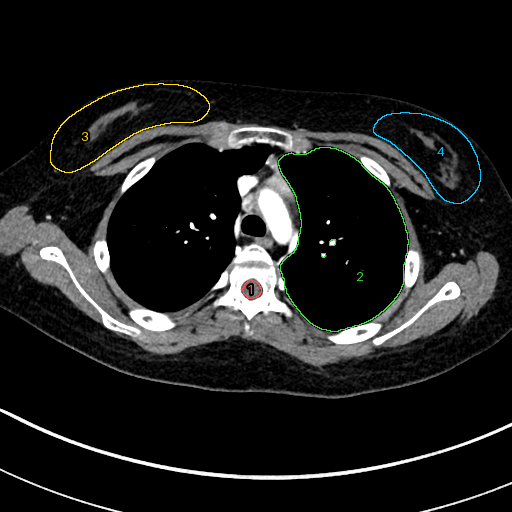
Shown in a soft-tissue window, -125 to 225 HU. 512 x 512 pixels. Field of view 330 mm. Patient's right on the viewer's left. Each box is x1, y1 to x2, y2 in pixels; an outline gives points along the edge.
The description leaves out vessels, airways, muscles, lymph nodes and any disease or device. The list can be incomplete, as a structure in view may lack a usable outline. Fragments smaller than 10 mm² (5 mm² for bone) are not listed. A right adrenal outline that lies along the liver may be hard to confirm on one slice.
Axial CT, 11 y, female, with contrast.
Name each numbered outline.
1: spinal canal
2: left lung
3: right breast
4: left breast
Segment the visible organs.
Right breast: outline [158, 83, 178, 84, 196, 90, 209, 103, 207, 113, 197, 121, 171, 122, 143, 129, 72, 172, 61, 171, 51, 164, 52, 139, 69, 116, 117, 90]
Right lung: outline [187, 144, 202, 144, 220, 153, 256, 148, 265, 154, 265, 160, 257, 170, 243, 173, 235, 179, 239, 210, 232, 226, 233, 256, 217, 280, 188, 305, 159, 311, 130, 296, 116, 279, 110, 264, 108, 225, 120, 199, 158, 161] with a hole [191, 221, 198, 228, 198, 232, 189, 228]
Spinal canal: outline [249, 280, 256, 281, 261, 288, 260, 294, 253, 298, 248, 298, 243, 293, 242, 290, 244, 284]
Esophagus: x1=256 y1=237 x2=272 y2=248
Left lung: outline [319, 147, 336, 148, 349, 154, 387, 187, 399, 208, 408, 239, 403, 284, 394, 300, 372, 319, 338, 331, 321, 329, 300, 313, 286, 293, 280, 271, 282, 261, 296, 248, 301, 220, 296, 197, 280, 171, 278, 160, 291, 152, 305, 154]
Left breast: outline [400, 112, 433, 116, 451, 124, 467, 138, 477, 156, 480, 169, 479, 185, 467, 200, 461, 203, 444, 200, 425, 174, 406, 155, 373, 132, 374, 124, 382, 116]
Bones: outline [50, 246, 56, 247, 61, 251, 73, 276, 80, 287, 100, 308, 113, 319, 127, 326, 136, 328, 139, 332, 131, 336, 124, 332, 116, 331, 114, 329, 107, 327, 104, 324, 102, 315, 98, 309, 82, 294, 72, 279, 70, 273, 60, 263, 53, 260, 44, 259, 40, 255, 40, 250, 42, 248]; outline [99, 241, 105, 242, 109, 256, 108, 265, 103, 271, 98, 267, 94, 256, 94, 247, 96, 243]; outline [151, 158, 154, 161, 150, 168, 136, 181, 124, 190, 122, 190, 124, 181, 129, 173, 137, 165]; outline [138, 309, 149, 310, 162, 314, 173, 325, 170, 328, 161, 331, 149, 330, 137, 323, 132, 318, 130, 313]; x1=215 y1=272 x2=227 y2=287; outline [254, 244, 262, 248, 271, 259, 276, 279, 273, 287, 274, 295, 277, 300, 285, 305, 289, 314, 284, 311, 268, 310, 265, 312, 261, 310, 249, 319, 240, 309, 217, 303, 230, 288, 230, 274, 235, 267, 234, 260, 237, 256, 237, 247, 243, 250] with a hole [250, 277, 254, 277, 261, 284, 263, 290, 262, 294, 254, 300, 247, 299, 240, 291, 242, 283]; outline [235, 127, 270, 128, 282, 132, 284, 134, 290, 135, 293, 138, 294, 143, 291, 149, 285, 149, 279, 145, 273, 145, 261, 141, 252, 141, 249, 143, 246, 142, 239, 147, 230, 147, 227, 143, 230, 132]; x1=280 y1=280 x2=283 y2=289; outline [369, 323, 378, 324, 380, 326, 379, 329, 372, 336, 362, 341, 341, 344, 336, 343, 330, 339, 331, 336, 336, 336, 345, 330]; outline [363, 157, 374, 161, 384, 170, 389, 180, 388, 184, 371, 172, 363, 164, 361, 160]; outline [451, 281, 454, 282, 460, 289, 459, 295, 457, 297, 453, 299, 437, 301, 425, 309, 409, 325, 385, 339, 381, 343, 374, 343, 373, 341, 376, 338, 379, 338, 397, 329, 410, 320, 444, 285]; outline [410, 251, 415, 252, 418, 255, 419, 267, 415, 281, 410, 286, 408, 286, 405, 282, 405, 266, 406, 258]
Skin surface: outline [167, 79, 373, 94, 415, 104, 457, 126, 485, 153, 510, 190, 510, 334, 478, 355, 425, 381, 327, 399, 214, 391, 134, 377, 63, 345, 1, 309, 1, 170, 26, 154, 89, 100, 124, 86]